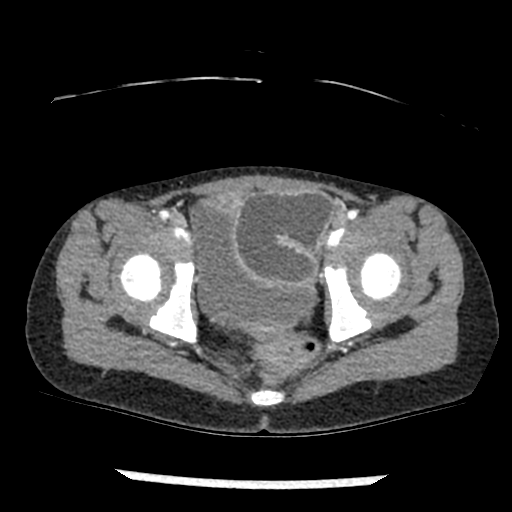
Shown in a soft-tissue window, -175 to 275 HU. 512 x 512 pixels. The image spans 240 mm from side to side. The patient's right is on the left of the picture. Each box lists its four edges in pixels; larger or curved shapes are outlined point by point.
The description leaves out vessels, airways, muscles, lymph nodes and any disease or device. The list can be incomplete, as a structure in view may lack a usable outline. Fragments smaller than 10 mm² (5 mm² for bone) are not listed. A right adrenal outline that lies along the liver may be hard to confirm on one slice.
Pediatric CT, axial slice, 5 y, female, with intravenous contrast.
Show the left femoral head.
At left=361, top=254, right=400, bottom=298.
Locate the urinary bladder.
Outline (203, 199) (220, 202) (233, 210) (234, 250) (251, 277) (265, 284) (306, 284) (314, 290) (314, 301) (305, 315) (284, 324) (264, 325) (211, 315) (202, 309) (190, 211) (196, 202).
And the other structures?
- Small intestine: outline (308, 188) (326, 193) (335, 203) (335, 210) (320, 241) (316, 278) (312, 282) (275, 283) (255, 278) (243, 266) (236, 251) (236, 211) (214, 194) (221, 191)
- Rectum: outline (282, 332) (295, 332) (311, 336) (319, 341) (321, 350) (315, 359) (299, 366) (281, 384) (271, 386) (264, 383) (260, 378) (256, 365) (248, 356) (248, 351) (256, 343) (265, 342) (272, 334)
- Uterus and cervix: left=239, top=324, right=288, bottom=340
- Right femoral head: left=121, top=254, right=160, bottom=300
- Other bones: outline (178, 262) (191, 262) (193, 265) (193, 275) (189, 293) (190, 310) (195, 325) (195, 341) (193, 342) (161, 332) (149, 325) (150, 318) (156, 314) (158, 308) (162, 306) (170, 296) (172, 287) (176, 282) (174, 268); left=174, top=228, right=189, bottom=241; left=252, top=390, right=282, bottom=404; outline (327, 266) (335, 270) (339, 267) (345, 268) (346, 279) (350, 291) (358, 305) (365, 310) (365, 316) (371, 322) (371, 326) (366, 330) (340, 341) (334, 341) (330, 336) (332, 305) (328, 284) (324, 275) (324, 269); left=327, top=228, right=344, bottom=245
- Outer skin contour: outline (227, 166) (287, 166) (326, 172) (408, 192) (447, 213) (467, 234) (481, 258) (497, 316) (493, 348) (473, 387) (458, 400) (430, 411) (354, 430) (286, 437) (219, 435) (173, 427) (84, 401) (47, 381) (28, 349) (26, 305) (38, 263) (62, 224) (88, 202) (114, 190)